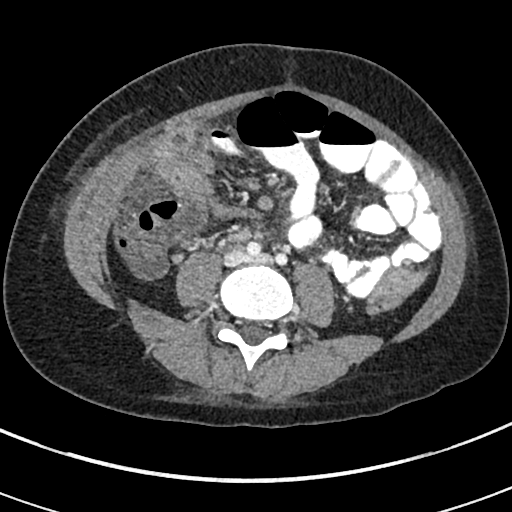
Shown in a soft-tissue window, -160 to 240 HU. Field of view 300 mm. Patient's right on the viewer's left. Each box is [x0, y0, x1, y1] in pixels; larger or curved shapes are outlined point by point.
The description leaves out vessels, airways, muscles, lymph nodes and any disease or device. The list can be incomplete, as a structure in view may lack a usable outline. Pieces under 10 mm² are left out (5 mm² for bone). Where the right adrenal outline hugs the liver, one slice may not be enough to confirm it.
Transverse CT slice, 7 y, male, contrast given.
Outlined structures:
Small intestine: outline 282,89 308,94 369,127 392,144 420,178 439,218 441,245 427,279 407,298 387,293 364,303 343,288 320,258 327,250 335,248 352,260 372,259 389,254 410,235 402,225 388,233 366,232 351,226 349,222 357,202 363,206 376,203 388,209 390,206 384,199 386,192 365,179 363,167 354,173 345,173 326,162 317,137 302,139 320,173 314,195 314,206 322,223 316,253 296,252 284,234 283,222 296,190 296,179 273,167 258,151 243,143 239,144 243,152 241,157 217,157 213,160 213,194 226,205 259,211 259,220 229,218 217,221 173,247 149,230 114,224 118,208 136,172 162,137 183,126 230,120 244,103; 105.5 cm². Large intestine at [112, 227, 170, 281]; [365, 295, 400, 315]; 9.8 cm². Bones at outline 224,328 234,331 240,336 246,344 250,346 259,345 267,338 282,333 287,341 285,347 281,349 269,347 264,350 254,362 252,367 248,369 240,348 235,343 221,340 218,337 218,333 220,330; outline 252,266 268,267 286,281 292,297 292,307 288,312 273,319 254,319 235,315 224,305 221,296 223,282 236,270. Skin surface: outline 238,43 330,49 370,60 404,81 453,134 487,193 510,265 510,325 494,356 477,373 427,398 372,417 281,429 208,427 143,419 98,407 48,381 22,355 1,311 1,267 20,207 41,167 87,112 128,82 193,52.